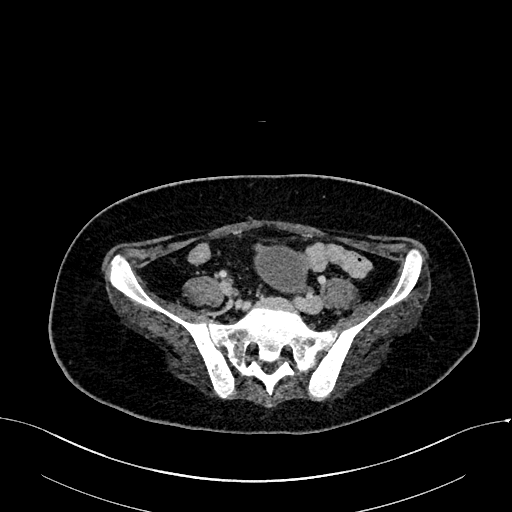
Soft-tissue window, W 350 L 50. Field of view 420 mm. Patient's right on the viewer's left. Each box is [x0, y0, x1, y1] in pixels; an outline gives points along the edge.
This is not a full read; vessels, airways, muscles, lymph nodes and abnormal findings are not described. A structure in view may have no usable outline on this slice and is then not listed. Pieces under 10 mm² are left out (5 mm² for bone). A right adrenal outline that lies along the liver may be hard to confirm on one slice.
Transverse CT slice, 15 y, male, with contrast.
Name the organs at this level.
Large intestine and urinary bladder.
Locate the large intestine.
At [188, 243, 211, 264]; [252, 242, 264, 251]; outline 322,242 339,244 345,248 358,252 372,263 371,269 363,277 354,278 350,276 340,265 331,261 322,271 313,271 310,268 308,256 304,250 312,244.
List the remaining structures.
- Urinary bladder: [254, 245, 308, 294]
- Skeleton: outline 412,251 421,258 413,287 406,296 382,309 356,333 333,387 323,396 310,391 310,380 335,340 318,349 313,362 305,369 298,367 289,343 284,344 272,360 259,356 260,347 256,342 248,343 246,351 265,374 271,375 285,362 293,371 291,375 282,376 273,385 271,393 261,379 246,375 236,367 225,345 219,346 217,349 233,378 233,388 223,397 214,388 204,359 188,330 163,312 126,295 110,279 112,261 119,256 154,303 185,322 204,323 208,329 210,324 235,324 253,309 263,308 293,313 310,330 327,332 334,329 339,336 389,299
- Outer skin contour: outline 243,174 337,176 398,192 430,208 455,233 473,271 479,304 479,330 471,350 438,383 420,395 366,419 301,435 240,435 164,425 107,407 83,393 70,382 58,364 48,334 54,286 72,241 99,212 137,192 182,180